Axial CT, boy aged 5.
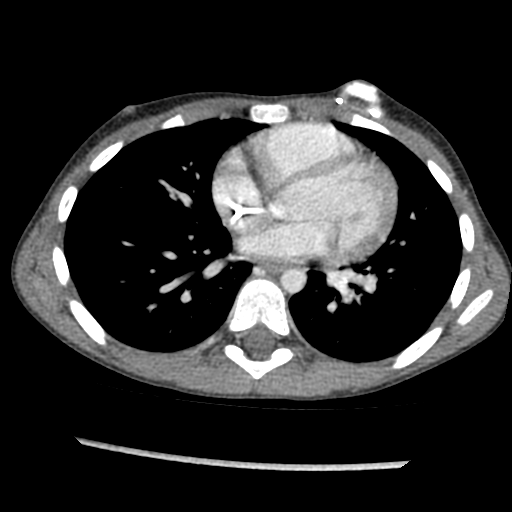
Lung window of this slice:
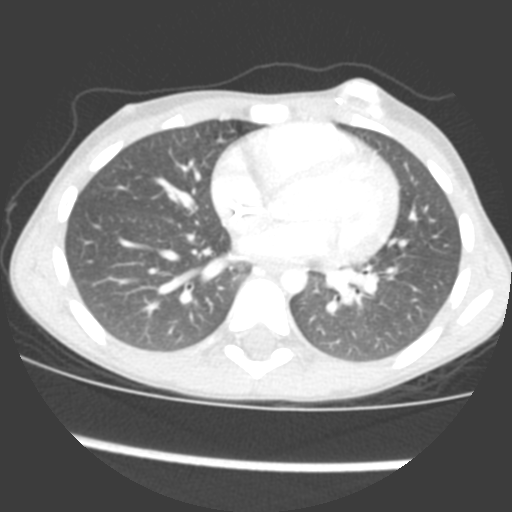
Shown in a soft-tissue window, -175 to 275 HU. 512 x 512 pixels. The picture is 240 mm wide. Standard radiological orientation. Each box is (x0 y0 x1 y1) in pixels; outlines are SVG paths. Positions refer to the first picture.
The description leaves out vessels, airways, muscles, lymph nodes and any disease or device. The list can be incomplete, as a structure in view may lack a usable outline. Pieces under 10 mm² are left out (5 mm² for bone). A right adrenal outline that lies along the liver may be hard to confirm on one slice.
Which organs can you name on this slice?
Right lung, heart, vertebral canal, esophagus and left lung.
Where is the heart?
Outline M298 122H324L338 128L371 151L390 173L395 185L393 219L385 237L367 255L344 263L309 266L259 259L237 246L224 223L213 193L214 176L224 155L238 144L271 128Z.
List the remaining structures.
- Right lung: outline M231 115H243L264 126L227 153L212 184L213 200L231 234L234 256L250 262L251 273L241 286L224 323L203 341L169 353H152L126 346L103 329L72 285L62 236L80 186L122 147L143 134L182 126L204 117Z
- Vertebral canal: (244 329 274 357)
- Esophagus: (266 263 282 275)
- Left lung: outline M339 123L389 136L413 153L447 196L457 218L461 239L457 276L447 299L428 327L400 351L369 361L345 360L319 350L303 336L289 308L291 297L304 288L310 271L324 276L326 285L339 294L341 303L349 304L359 298L355 287L368 294L373 293L378 277L366 262L386 241L396 218L399 187L392 171L373 150L341 130L337 126Z
- Bone: (52 247 68 284); (58 186 76 221); outline M72 300L78 302L100 326L104 334V343L101 344L94 340L78 322L70 307V302Z; (90 142 122 170); (163 115 183 127); outline M228 345H234L238 347L243 352V355L248 360L251 361H267L271 358L273 352L280 348L288 349L291 352L292 356L286 362L276 366L266 372L261 377L256 379L226 355L225 348Z; (230 279 288 335); (251 104 287 122); (351 114 389 133); outline M437 327L441 328V331L437 339L426 351L411 363L403 367L395 368L393 366L397 358L408 347Z; (428 160 452 192); (451 269 470 307); outline M487 290H491L492 292L491 297L487 303L470 320L464 324L459 323L458 319L466 308L478 296Z; (459 214 474 250)
- Body surface (skin): outline M354 81L377 87L424 118L446 139L459 158L489 223L510 253V303L495 329L476 345L404 381L356 397L313 402L220 399L155 387L117 373L61 341L20 301L12 282V260L26 226L76 150L118 112L143 102L186 93L298 94L327 90Z